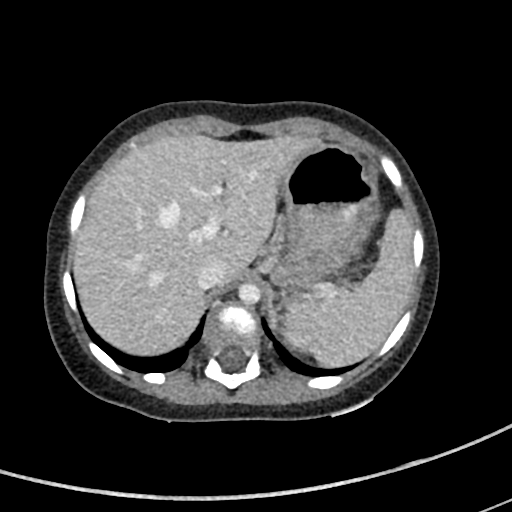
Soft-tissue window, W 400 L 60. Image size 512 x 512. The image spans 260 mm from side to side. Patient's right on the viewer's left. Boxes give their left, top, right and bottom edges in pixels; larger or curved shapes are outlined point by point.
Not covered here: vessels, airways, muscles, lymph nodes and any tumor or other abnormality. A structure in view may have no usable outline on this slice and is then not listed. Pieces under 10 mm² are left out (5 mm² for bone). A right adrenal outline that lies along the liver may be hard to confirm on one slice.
Axial CT, female, 4 years old, with contrast.
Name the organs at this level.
Liver, right lung, spinal canal, left adrenal gland, pancreas, left lung, stomach, left kidney, spleen and large intestine.
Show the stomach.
Outline (324, 144) (342, 146) (366, 163) (377, 184) (378, 214) (363, 249) (343, 274) (294, 286) (289, 282) (283, 263) (287, 213) (277, 186) (282, 173) (294, 160).
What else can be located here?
- Liver: outline (182, 136) (206, 136) (219, 142) (253, 142) (286, 137) (313, 137) (320, 141) (297, 155) (277, 177) (271, 229) (246, 268) (228, 282) (224, 280) (221, 269) (202, 268) (196, 277) (202, 291) (202, 310) (187, 336) (170, 350) (137, 354) (110, 342) (89, 321) (75, 281) (74, 255) (88, 199) (111, 169) (137, 148)
- Right lung: outline (94, 336) (111, 350) (136, 362) (163, 358) (179, 350) (184, 350) (186, 355) (185, 358) (176, 367) (169, 369) (167, 371) (138, 371) (136, 369) (131, 369) (119, 363) (95, 341) (93, 337); left=192, top=332, right=198, bottom=342
- Spinal canal: left=218, top=346, right=245, bottom=372
- Left adrenal gland: left=265, top=287, right=275, bottom=328
- Pancreas: left=270, top=265, right=286, bottom=286
- Left lung: outline (275, 342) (278, 343) (293, 358) (301, 363) (312, 368) (333, 371) (333, 373) (325, 375) (308, 375) (291, 369) (284, 363) (280, 357) (275, 347)
- Left kidney: left=283, top=329, right=308, bottom=348
- Spleen: outline (395, 209) (405, 211) (411, 221) (413, 294) (389, 334) (372, 353) (347, 365) (322, 366) (316, 360) (309, 336) (302, 329) (287, 325) (284, 309) (296, 302) (358, 287) (378, 263) (387, 219)
- Large intestine: left=376, top=202, right=391, bottom=227
- Bones: left=63, top=272, right=75, bottom=309; left=71, top=196, right=84, bottom=232; outline (91, 343) (104, 352) (120, 369) (121, 372) (119, 373) (114, 371) (103, 364) (92, 353) (89, 345); left=144, top=373, right=164, bottom=383; outline (254, 353) (257, 356) (259, 373) (255, 377) (243, 381) (235, 387) (230, 388) (221, 382) (207, 376) (205, 373) (205, 370) (210, 360) (213, 359) (218, 364) (220, 370) (223, 373) (230, 375) (240, 374) (246, 370) (248, 363); left=221, top=307, right=254, bottom=332; left=308, top=376, right=341, bottom=388; outline (407, 313) (409, 314) (409, 319) (403, 333) (389, 349) (381, 354) (380, 352) (390, 334) (400, 320); left=382, top=158, right=400, bottom=185; left=413, top=231, right=422, bottom=265
- Skin surface: outline (183, 100) (245, 103) (311, 101) (337, 106) (378, 129) (409, 165) (425, 196) (437, 233) (437, 292) (429, 322) (415, 351) (396, 377) (362, 407) (343, 415) (316, 419) (167, 421) (94, 396) (71, 376) (60, 359) (44, 311) (46, 239) (56, 201) (78, 165) (116, 125) (146, 108)